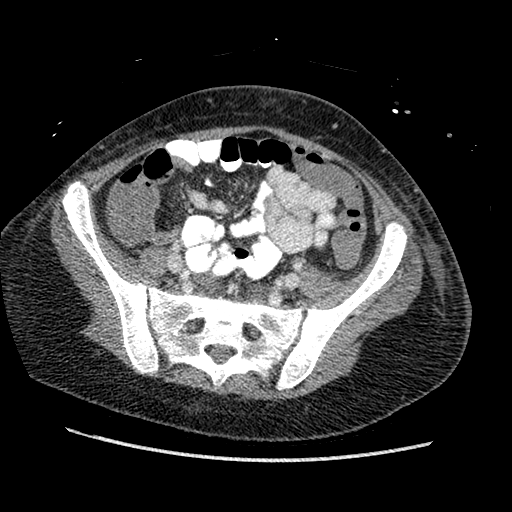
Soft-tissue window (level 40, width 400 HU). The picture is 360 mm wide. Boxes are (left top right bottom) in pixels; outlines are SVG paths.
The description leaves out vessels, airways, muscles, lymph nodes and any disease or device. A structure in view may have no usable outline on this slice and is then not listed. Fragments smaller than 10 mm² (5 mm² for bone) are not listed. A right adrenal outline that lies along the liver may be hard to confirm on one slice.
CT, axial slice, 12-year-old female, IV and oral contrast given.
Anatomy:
[{"structure": "small intestine", "location": ["outline M234 136L271 137L287 142L295 153L297 175L336 200V219L328 230L327 248L320 251L311 246L285 253L257 281L242 268L234 269L225 277H219L212 271H191L186 264L187 249L182 240V227L192 214L208 216L221 224L242 220L270 169L242 163L238 169L228 173L217 162L201 161L183 172L176 166L166 146V142L171 140L200 142Z", "outline M186 186H190L205 194L223 201L229 207L228 213L225 215H220L194 207L188 202L185 197L184 189Z"], "area": "about 71.3 cm² on this slice"},
{"structure": "large intestine", "location": ["outline M156 147L165 148L169 152L173 167L171 176L160 188V204L155 212L154 224L160 231L178 224L180 235L176 240L163 244L140 242L126 245L114 238L109 230L106 217L108 192L119 174Z", "outline M298 145L337 164L351 174L361 187L366 227L357 262L351 269L341 268L334 256L332 233L337 223L338 200L330 191L306 181L298 164Z"], "area": "about 42.8 cm² on this slice"},
{"structure": "skeleton", "location": ["outline M76 182L87 191L94 233L104 257L122 279L146 287V322L157 354V368L152 371L142 372L132 363L124 346L119 309L109 284L68 219L63 199L68 188Z", "outline M148 288L173 295L187 293L281 310L301 309V319L287 348H277L281 354L279 359L275 356L265 358L272 361L269 367L261 371L250 369L244 373H233L222 382L220 378L215 383L204 370L183 361H171L170 354L158 341L161 333L154 328V318L149 316L151 299Z with a hole M194 317L206 320L203 331L185 336L181 328Z with a hole M247 325L260 333L254 347L241 335V330Z with a hole M213 342L235 345L239 352L229 361L214 364L205 351V346Z", "outline M392 223L402 228L406 240L399 263L389 279L340 322L325 343L311 372L293 386L279 389L278 383L283 366L300 339L308 310L338 306L365 281L380 254L386 228Z"]},
{"structure": "outer skin contour", "location": ["outline M244 84L304 92L338 106L360 122L396 158L426 197L453 250L467 290L471 308L469 334L453 371L422 398L383 421L353 433L312 441H228L113 413L34 379L12 332L1 294V230L74 161L116 129L186 94Z"]}]